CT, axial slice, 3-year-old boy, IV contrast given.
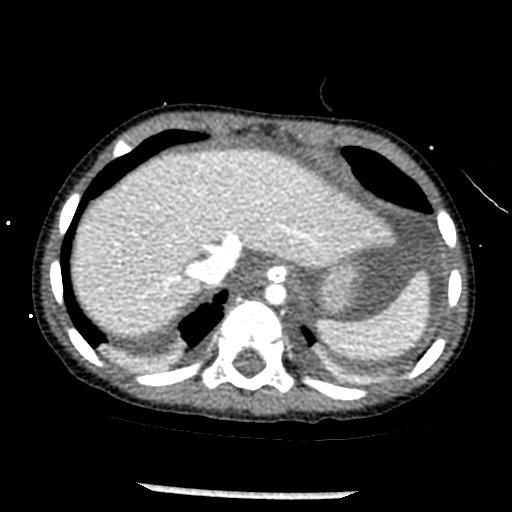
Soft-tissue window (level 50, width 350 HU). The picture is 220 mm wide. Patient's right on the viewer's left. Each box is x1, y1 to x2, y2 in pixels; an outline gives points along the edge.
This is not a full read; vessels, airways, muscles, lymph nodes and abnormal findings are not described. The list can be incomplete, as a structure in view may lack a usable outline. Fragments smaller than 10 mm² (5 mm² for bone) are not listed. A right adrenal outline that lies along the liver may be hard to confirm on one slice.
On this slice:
| Organ or tissue | Where |
|---|---|
| Spinal canal | x1=233 y1=349 x2=263 y2=375 |
| Right lung | outline [72, 229, 72, 233, 68, 241, 69, 249, 67, 255, 67, 278, 69, 289, 72, 296, 71, 299, 79, 310, 79, 312, 99, 334, 100, 339, 93, 343, 90, 342, 77, 327, 72, 318, 70, 313, 70, 306, 67, 302, 65, 280, 63, 275, 63, 247]; outline [170, 130, 193, 133, 197, 136, 194, 139, 171, 143, 152, 153, 128, 169, 96, 195, 87, 199, 80, 213, 77, 217, 76, 216, 86, 191, 94, 179, 109, 164, 129, 154, 149, 138]; outline [215, 304, 218, 307, 214, 313, 216, 315, 218, 314, 219, 318, 205, 334, 196, 342, 191, 344, 183, 335, 182, 330, 180, 328, 181, 324, 188, 317, 195, 314, 200, 309, 207, 309]; 6.6 cm² |
| Left lung | outline [349, 146, 369, 150, 383, 157, 419, 188, 425, 197, 429, 210, 423, 211, 397, 203, 379, 195, 365, 185, 354, 172, 343, 153, 344, 149]; 4.7 cm² |
| Esophagus | x1=259 y1=261 x2=292 y2=283; 1.2 cm² |
| Liver | outline [234, 148, 270, 150, 302, 165, 379, 215, 393, 231, 395, 245, 363, 249, 328, 265, 309, 267, 250, 249, 234, 233, 227, 231, 216, 241, 202, 243, 199, 253, 183, 267, 182, 274, 197, 280, 202, 289, 166, 324, 132, 336, 117, 335, 103, 329, 82, 308, 72, 280, 74, 240, 86, 211, 102, 195, 151, 160, 177, 152]; 62.6 cm² |
| Spleen | outline [422, 269, 426, 271, 429, 286, 428, 315, 422, 334, 406, 352, 378, 361, 350, 359, 333, 350, 318, 334, 315, 324, 318, 319, 355, 322, 378, 314, 396, 299, 411, 278]; 9.7 cm² |
| Stomach | x1=315 y1=261 x2=363 y2=315; 3.7 cm² |
| Bones | x1=50 y1=261 x2=62 y2=302; x1=59 y1=194 x2=78 y2=233; x1=69 y1=329 x2=101 y2=365; x1=114 y1=141 x2=130 y2=155; outline [195, 364, 198, 364, 195, 373, 180, 381, 171, 384, 159, 386, 149, 385, 141, 383, 137, 379, 140, 376, 159, 373, 163, 371, 178, 370]; outline [246, 301, 263, 304, 279, 322, 281, 334, 278, 338, 283, 348, 280, 356, 281, 366, 293, 381, 286, 391, 280, 391, 271, 384, 250, 389, 239, 387, 229, 381, 223, 381, 214, 387, 209, 387, 204, 382, 204, 372, 219, 355, 219, 339, 224, 336, 221, 331, 222, 324, 233, 309] with a hole [248, 345, 258, 349, 266, 361, 266, 367, 250, 379, 241, 375, 231, 364, 241, 347]; outline [306, 379, 317, 380, 335, 386, 361, 390, 364, 394, 354, 399, 333, 398, 307, 383, 305, 381]; outline [439, 339, 444, 341, 441, 353, 422, 372, 413, 377, 410, 377, 409, 375, 413, 371, 418, 362, 433, 344]; x1=437 y1=212 x2=455 y2=246; x1=448 y1=270 x2=461 y2=305 |
| Skin surface | outline [177, 103, 214, 104, 284, 114, 338, 115, 383, 128, 425, 158, 459, 212, 471, 247, 475, 278, 474, 312, 467, 339, 455, 361, 431, 387, 395, 409, 364, 419, 317, 423, 236, 423, 137, 407, 84, 383, 67, 369, 43, 336, 32, 300, 32, 265, 46, 215, 75, 166, 108, 133, 142, 112] |